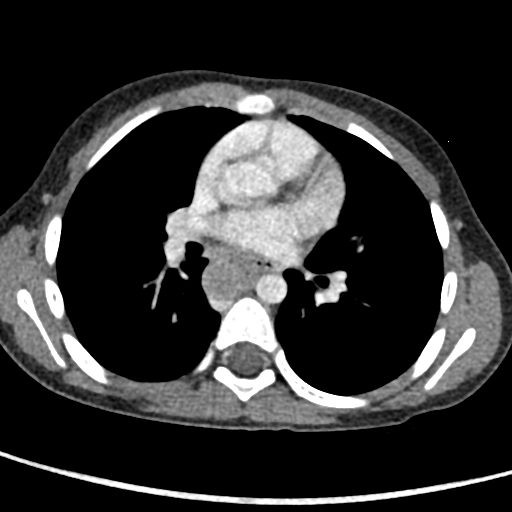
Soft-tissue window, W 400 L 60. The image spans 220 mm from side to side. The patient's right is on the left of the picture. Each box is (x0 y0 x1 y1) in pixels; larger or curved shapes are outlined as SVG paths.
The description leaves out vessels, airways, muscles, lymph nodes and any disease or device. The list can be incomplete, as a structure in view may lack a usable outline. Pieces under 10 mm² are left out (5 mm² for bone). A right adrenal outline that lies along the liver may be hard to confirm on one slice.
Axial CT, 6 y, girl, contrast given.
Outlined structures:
- Spinal canal: (229 343 263 375)
- Right lung: outline M188 108H222L235 113L240 121L224 131L204 151L197 165L189 202L170 210L161 206L164 238L159 244L164 260L157 275L144 281L130 300L152 286L149 311L153 312L169 270L180 280L187 282L190 279L182 265L190 261L186 255L187 246L195 243L201 248L198 257L206 260L199 274V286L208 307L219 316V322L200 359L191 368L169 379H134L103 365L84 346L76 332L58 279L62 222L81 182L114 147L149 120Z
- Left lung: outline M299 117L310 118L350 134L390 160L423 197L441 253L439 306L425 344L400 373L376 387L357 393L325 391L303 379L290 364L276 332V319L290 289L285 275L287 271L297 273L310 286L315 308L337 304L343 294L365 308H374L350 291L345 269L315 271L307 265L308 257L333 230L342 225V215L348 202V177L340 158L300 124L297 121Z with a hole M355 231L362 233L366 242V250L358 256L345 240Z
- Heart: outline M256 120H280L304 130L336 162L343 182L339 211L325 231L295 247L269 253L251 252L220 241L203 224L195 200L198 173L214 145L234 128Z
- Esophagus: (236 252 276 270)
- Bones: outline M21 289H24L29 293L36 314L54 349L62 359L64 363L63 366H61L54 359L46 341L35 322L18 304L17 293Z; (45 217 60 263); (45 279 63 317); outline M64 334H68L73 337L102 368L106 380L105 382H100L88 375L74 361L64 343Z; outline M158 108L156 113L132 128L92 165L88 166L91 159L97 151L110 137L124 125L140 114Z; (197 351 212 371); outline M219 367L226 368L236 378L248 380L255 379L264 370L269 369L273 372L274 380L244 401L240 399L229 387L214 376V372Z; (215 298 276 351); (237 95 272 113); outline M280 350L283 352L285 361L292 371L311 387L328 394L360 399L363 400L365 403L356 407H330L317 404L299 395L292 388L276 363V355Z; outline M351 123L361 127L372 135L384 146L392 156L389 157L363 138L348 131V126Z; outline M440 329H443L445 331L444 339L437 355L422 373L414 377V367L422 351L431 337Z; outline M469 328H473L475 331V336L471 345L447 367L432 387L426 389V383L446 360L464 332Z; (431 203 449 247); (441 272 457 312)
- Skin surface: outline M186 69L307 80L361 92L404 112L438 142L455 168L479 218L510 260V355L477 390L449 407L386 427L325 432L210 429L139 419L73 401L41 385L1 352V209L28 187L62 133L88 106L134 80Z